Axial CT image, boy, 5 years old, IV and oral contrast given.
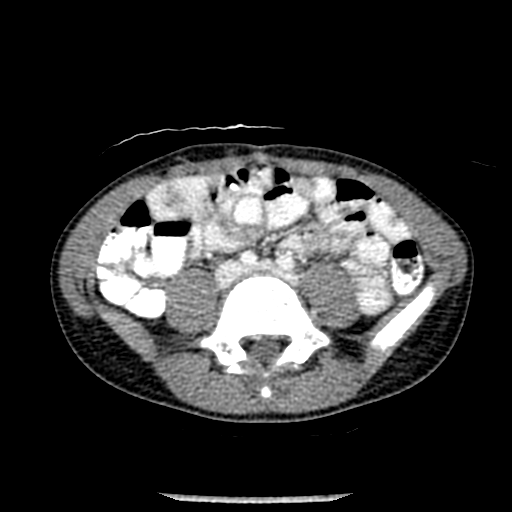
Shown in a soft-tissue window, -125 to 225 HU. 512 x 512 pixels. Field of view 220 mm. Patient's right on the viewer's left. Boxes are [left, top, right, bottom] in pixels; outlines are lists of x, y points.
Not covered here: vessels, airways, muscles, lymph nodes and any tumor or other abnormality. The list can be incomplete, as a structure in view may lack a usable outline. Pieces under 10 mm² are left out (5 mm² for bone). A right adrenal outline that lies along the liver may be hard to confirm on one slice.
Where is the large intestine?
Outline 139,197 146,201 150,211 147,242 140,251 130,257 127,268 143,286 163,290 165,309 156,318 135,315 106,300 99,290 96,277 97,257 104,239 124,210; [390, 238, 424, 295].
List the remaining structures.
- Small intestine: outline 260,159 276,162 296,173 342,175 361,180 375,189 402,217 411,235 395,239 389,248 388,278 393,302 388,308 371,316 362,314 351,280 334,257 321,256 302,262 289,251 278,253 274,249 278,237 234,253 208,255 164,280 148,279 134,270 133,259 145,250 150,239 153,213 146,194 153,186 176,176 223,170
- Skeleton: outline 256,276 277,278 293,290 312,325 329,341 316,348 301,363 278,363 292,342 290,335 245,335 238,340 245,353 245,358 236,362 240,371 229,372 229,367 220,362 216,353 202,346 201,342 215,331 229,294 243,281; outline 427,287 431,289 430,291 432,293 428,305 402,334 401,337 384,348 382,348 378,343 375,343 374,338 376,335
- Outer skin contour: outline 216,141 316,146 362,158 405,179 459,225 473,257 471,294 459,335 434,371 400,393 320,419 284,424 242,424 199,417 135,397 105,382 84,365 64,336 51,295 51,262 60,235 92,196 125,172 172,150